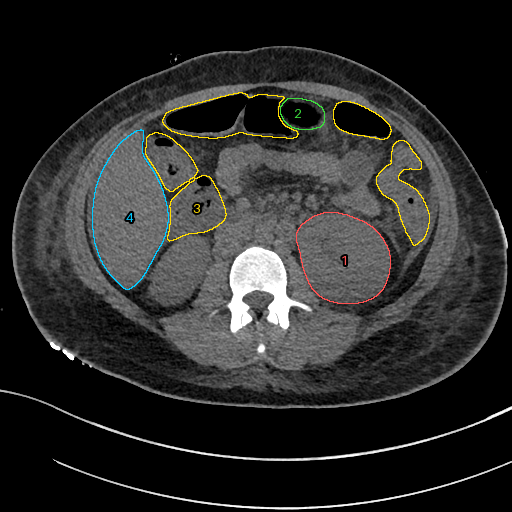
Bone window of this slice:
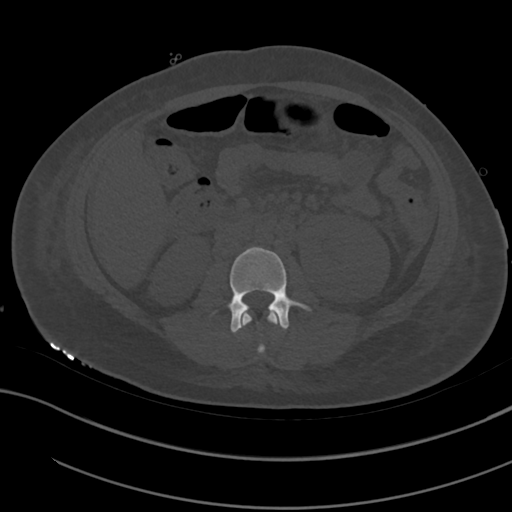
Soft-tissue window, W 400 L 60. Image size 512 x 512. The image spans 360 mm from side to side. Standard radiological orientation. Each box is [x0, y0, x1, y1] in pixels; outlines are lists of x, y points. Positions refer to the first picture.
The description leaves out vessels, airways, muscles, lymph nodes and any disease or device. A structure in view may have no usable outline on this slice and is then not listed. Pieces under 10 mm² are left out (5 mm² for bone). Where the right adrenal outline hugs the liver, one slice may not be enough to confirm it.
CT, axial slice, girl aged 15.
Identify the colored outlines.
1: left kidney
2: stomach
3: large intestine
4: liver
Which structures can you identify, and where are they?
The liver is at outline 140,129 143,130 142,152 163,190 168,222 163,241 146,272 134,286 125,289 100,260 93,237 92,207 95,187 108,158 123,139; 41.4 cm². Large intestine: outline 154,132 169,136 188,153 198,170 195,178 201,175 211,178 226,213 224,220 217,226 204,232 189,233 169,241 167,239 170,201 189,182 173,191 164,187 145,154 146,137; outline 238,92 249,97 257,94 283,96 279,103 278,115 286,126 297,131 297,136 286,138 239,132 217,138 198,137 171,131 162,122 165,113 175,108; [333, 101, 391, 139]; outline 398,140 406,141 421,161 420,169 404,169 398,176 400,180 418,191 429,213 426,234 415,245 412,244 405,232 396,204 383,195 376,184 376,176 391,162 392,146; 66.9 cm². Right kidney at outline 187,236 202,236 209,243 210,255 205,273 187,300 174,305 156,303 149,295 149,285 154,269 168,248; 15.2 cm². Small intestine: outline 252,142 296,152 340,154 352,149 366,151 375,164 368,185 380,202 380,214 365,218 343,209 332,201 336,190 320,179 287,173 266,165 254,165 248,169 246,191 252,202 251,209 243,214 233,213 230,197 216,182 216,162 222,150; 32.2 cm². Stomach at [280, 98, 324, 129]; 5.9 cm². The left kidney is at outline 323,212 338,212 362,220 383,238 389,250 390,268 383,289 373,298 358,303 337,303 319,296 308,283 296,232 306,220; 34.0 cm². The bones are at outline 252,247 269,250 278,256 285,270 287,297 308,308 291,305 288,310 288,326 286,328 283,328 278,322 275,324 268,319 268,306 274,296 262,289 253,289 241,299 248,306 247,312 251,320 234,332 230,328 232,313 228,304 233,296 230,273 236,258; [258, 345, 264, 351]. The skin surface is at outline 266,46 322,50 382,74 416,98 447,129 477,171 507,237 510,274 489,336 479,350 448,377 396,399 346,407 277,409 211,405 158,395 103,373 45,338 34,323 14,272 12,226 20,193 36,163 52,143 99,102 137,80 183,66 203,54.